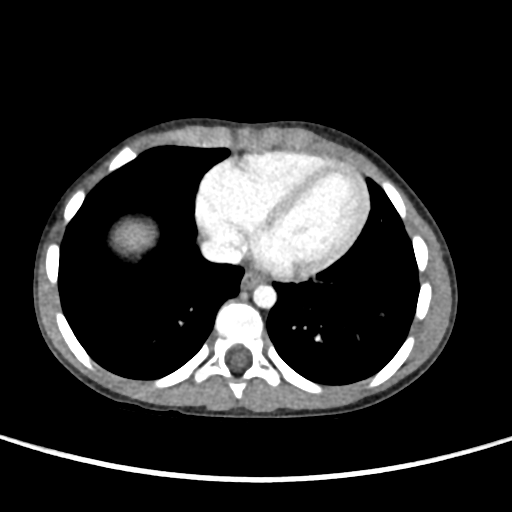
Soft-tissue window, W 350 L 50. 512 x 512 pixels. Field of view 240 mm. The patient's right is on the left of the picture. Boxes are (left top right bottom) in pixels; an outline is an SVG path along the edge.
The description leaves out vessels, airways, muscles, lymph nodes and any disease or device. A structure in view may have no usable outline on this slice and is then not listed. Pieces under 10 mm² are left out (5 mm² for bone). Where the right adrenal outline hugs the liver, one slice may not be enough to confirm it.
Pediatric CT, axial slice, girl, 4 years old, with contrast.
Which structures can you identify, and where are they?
Right lung at outline M173 147L226 151V155L209 167L197 182L191 213L194 228L191 243L206 262L237 268L239 285L234 295L219 304L207 336L184 363L160 377H127L99 363L74 332L60 295V251L68 225L101 182L145 152Z with a hole M132 202L150 203L164 209L174 239L168 241L170 251L145 269L116 274L104 268L99 261L97 235L115 210Z with a hole M176 317L188 318L181 336L177 335Z. The liver is at (110 216 157 256). The heart is at outline M268 152L301 153L340 162L361 175L367 191L368 212L348 248L320 270L297 280L272 277L253 265L212 255L196 223L198 191L211 169L232 156Z. The spinal canal is at (228 350 249 371). The esophagus is at (242 268 268 290). Left lung: outline M370 182L391 203L411 245L417 269L415 309L401 344L383 366L366 377L347 383L315 381L299 373L282 358L268 332V317L280 298L278 285L298 286L310 282L317 288L335 283V278L326 281L321 274L350 251L366 227L372 211Z with a hole M293 323H306L309 329L306 332L293 331L289 328Z with a hole M320 323L324 325L321 330L326 342L324 346L316 344L310 337Z with a hole M343 325L350 334L355 329L360 333L363 340L355 348L339 331Z. Bones: (46 245 58 282); outline M58 314H61L65 319L73 335L87 355L91 367H88L82 363L68 346L58 327Z; (64 192 83 220); (110 148 135 169); outline M204 345L208 349L207 355L186 378L168 386L160 387L156 384L159 380L173 373L187 363L199 352Z; outline M230 304L250 307L258 314L261 321L259 335L262 342L261 354L278 376L279 381L276 385L270 384L263 377H244L246 371L252 366L253 357L250 349L241 342L233 343L224 353V363L229 371L228 376L214 373L200 381L196 380L197 372L215 355L214 347L217 340L226 339V336L220 333L216 326L221 310Z; (230 383 245 397); outline M270 347L274 349L277 355L291 369L306 380L316 385L320 390L318 392H309L289 382L283 376L281 371L269 356L268 351Z; outline M409 338L413 339V344L407 357L399 367L381 383L377 385H371L372 381L378 373L395 356Z; (383 183 405 216); (413 236 428 270); (417 284 431 318). Skin surface: outline M192 117L243 122L297 120L329 126L367 145L405 181L428 210L445 240L457 286L456 312L449 337L436 359L420 376L393 395L344 415L298 421L246 422L199 419L123 403L89 387L57 359L38 325L33 293L36 253L52 211L71 184L119 142L155 124Z.